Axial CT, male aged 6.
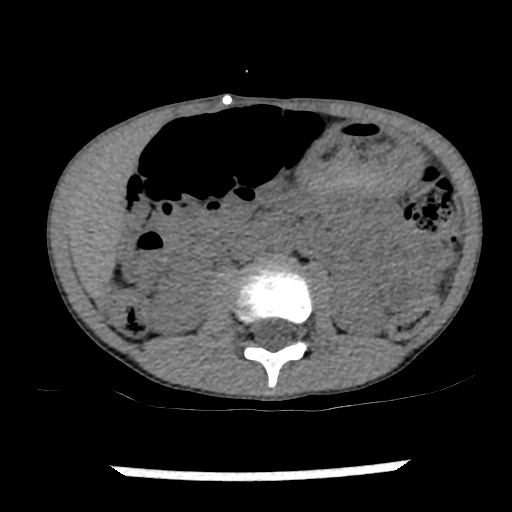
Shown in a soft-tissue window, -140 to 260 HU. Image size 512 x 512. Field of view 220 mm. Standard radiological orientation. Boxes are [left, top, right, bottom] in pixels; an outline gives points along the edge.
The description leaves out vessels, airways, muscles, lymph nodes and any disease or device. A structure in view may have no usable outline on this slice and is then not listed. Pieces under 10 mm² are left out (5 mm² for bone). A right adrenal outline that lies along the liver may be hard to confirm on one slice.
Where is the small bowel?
Outline 134,170 141,178 143,194 152,204 175,204 182,200 212,202 224,198 238,187 263,188 290,171 295,172 295,183 314,195 374,190 396,202 407,228 432,239 458,258 448,268 436,292 389,312 378,284 368,271 354,263 325,265 317,256 316,241 307,232 282,226 237,226 223,229 219,239 194,241 177,249 148,295 140,287 127,283 117,264 125,187.
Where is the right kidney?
Outline 200,243 214,244 219,253 217,274 205,316 198,326 185,332 158,332 151,327 149,321 150,304 158,282 179,251.
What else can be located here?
Liver: outline 159,120 163,121 138,152 125,179 112,270 103,293 94,298 84,288 71,258 67,234 70,204 86,170 104,147 134,128
Large bowel: [96, 277, 149, 338]; outline 249,103 317,111 324,115 327,125 293,168 265,185 239,185 223,197 207,201 190,198 175,202 151,201 147,197 142,176 135,166 145,145 168,120; outline 437,294 440,295 437,315 422,331 412,338 401,342 394,341 385,335 385,328 397,310; outline 427,165 449,176 459,199 464,221 464,234 459,253 429,235 408,226 402,216 398,200 416,184
Duodenum: outline 242,228 285,229 301,232 311,238 314,243 314,250 312,253 308,253 291,243 281,241 262,241 249,238 227,241 224,238 225,231
Vertebral canal: [255, 317, 292, 351]
Stomach: outline 352,119 385,123 407,135 420,147 422,168 416,181 405,192 394,196 371,187 356,187 316,193 297,182 298,170 314,144 335,125
Left kidney: outline 340,265 356,266 364,270 373,280 383,301 386,314 385,324 380,333 352,333 339,326 332,318 330,312 332,272 334,267
Bone: outline 266,272 292,274 305,283 310,301 310,311 305,319 296,322 284,317 274,315 261,317 252,313 244,289 256,277; outline 298,343 301,343 304,346 304,351 302,355 297,359 291,359 285,362 281,366 277,375 277,379 273,385 270,385 268,382 268,375 264,366 259,361 250,359 245,355 245,351 248,348 262,348 270,352 277,352 288,346
Body surface (skin): outline 221,94 285,100 347,100 393,110 436,130 463,157 475,182 481,206 483,228 475,274 449,324 412,361 390,377 347,393 289,401 238,401 190,393 157,383 113,357 84,332 68,310 54,280 46,243 50,201 66,165 85,144 119,122 150,110 207,100